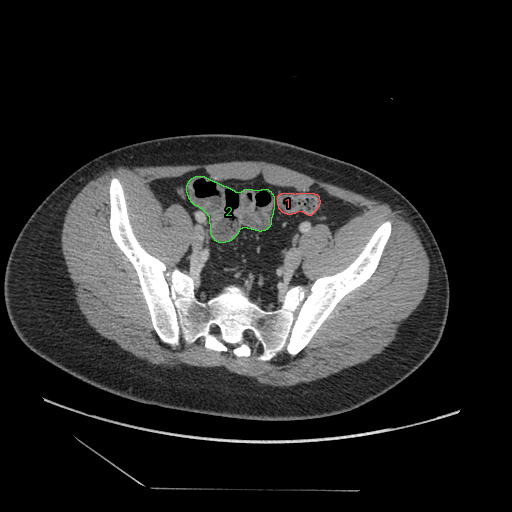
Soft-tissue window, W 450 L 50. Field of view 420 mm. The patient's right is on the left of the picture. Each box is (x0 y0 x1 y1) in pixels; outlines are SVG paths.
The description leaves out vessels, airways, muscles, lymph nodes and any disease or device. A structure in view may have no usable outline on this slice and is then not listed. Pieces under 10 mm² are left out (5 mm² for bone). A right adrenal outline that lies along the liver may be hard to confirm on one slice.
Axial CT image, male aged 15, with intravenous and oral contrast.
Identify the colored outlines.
1: large intestine
2: small intestine
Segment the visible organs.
Small intestine: outline M195 176H204L236 192L244 189H268L274 196L270 226L261 231L243 227L229 241L214 240L210 233L209 217L190 201L186 192L188 181Z; 24.7 cm²
Large intestine: (277 193 320 215); 5.7 cm²
Bones: outline M113 179L122 187L128 220L136 240L165 266L162 273L170 298L171 277L175 270L193 280L192 301L202 306L228 292V288H236L262 312L275 314L283 308L287 292L295 287L301 288L304 295L291 313L293 319L281 348L268 359H260L265 350L262 336L260 339L247 327L241 332L240 340L232 343L222 337L221 328L214 322L209 325L207 333L226 350L207 348L204 335L192 338V341L184 337L175 304L177 342L170 343L159 336L137 272L110 231V185Z; (234 344 250 356); outline M385 222H389L391 230L373 273L336 304L310 340L298 352L290 353L287 347L292 329L303 304L312 293L311 288L316 280L335 275L347 268L362 252L375 231Z
Skin surface: outline M192 134L257 136L300 146L370 172L414 206L437 243L449 284V307L443 333L432 353L416 370L378 397L339 415L306 421H250L179 411L112 395L48 363L21 340L8 315L2 284L14 243L38 206L72 173L103 154L147 140Z